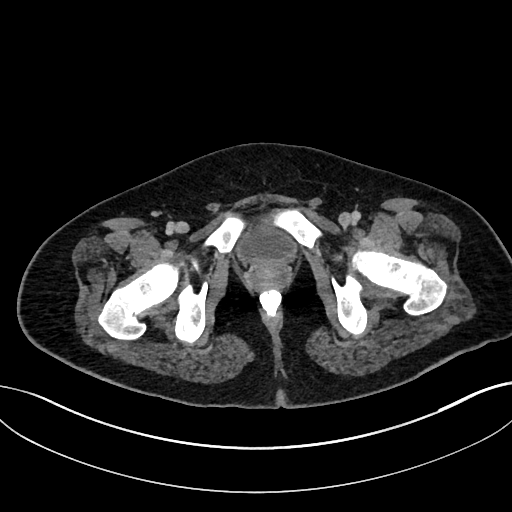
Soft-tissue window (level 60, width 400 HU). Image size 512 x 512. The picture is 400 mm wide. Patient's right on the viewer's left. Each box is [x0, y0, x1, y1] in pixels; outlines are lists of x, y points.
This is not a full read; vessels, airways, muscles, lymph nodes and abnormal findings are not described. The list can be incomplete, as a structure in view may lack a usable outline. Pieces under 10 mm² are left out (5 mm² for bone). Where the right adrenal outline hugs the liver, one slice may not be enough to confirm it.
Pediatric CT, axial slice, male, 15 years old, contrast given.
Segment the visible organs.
[{"structure": "right proximal femur", "location": ["outline 160,264 168,264 177,272 177,282 173,291 164,299 136,314 136,320 145,324 145,329 140,335 131,339 114,337 98,320 105,305 116,290 129,285"]},
{"structure": "urinary bladder", "location": ["[238, 225, 296, 264]"]},
{"structure": "prostate", "location": ["[255, 266, 282, 289]"]},
{"structure": "rectum", "location": ["[259, 289, 281, 316]"]},
{"structure": "left proximal femur", "location": ["outline 358,251 384,254 430,268 446,284 441,303 425,313 408,313 404,309 404,304 410,298 408,294 380,285 354,270 352,257"]},
{"structure": "other bones", "location": ["[175, 282, 207, 342]", "outline 228,217 237,218 242,222 243,226 232,248 227,252 220,252 214,245 206,244 206,241 210,235", "outline 293,210 299,212 320,232 320,234 314,240 312,247 310,248 300,243 287,230 275,223 277,216 281,213", "[332, 275, 367, 334]"]},
{"structure": "skin surface", "location": ["outline 258,142 305,146 329,152 422,182 472,207 486,220 511,255 511,336 468,351 398,387 351,401 299,409 195,407 143,395 79,371 45,353 26,337 16,312 18,291 30,260 50,235 99,202 191,160 225,148"]}]